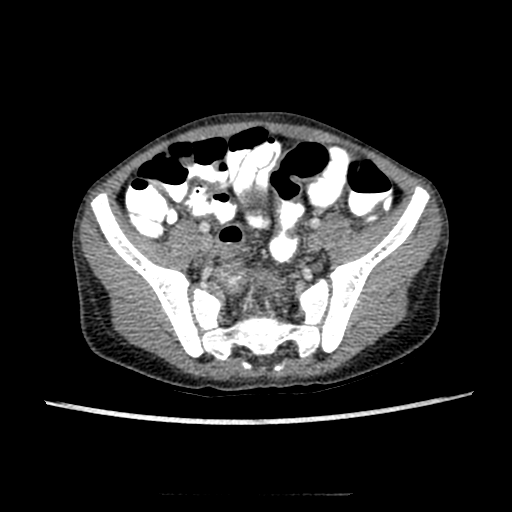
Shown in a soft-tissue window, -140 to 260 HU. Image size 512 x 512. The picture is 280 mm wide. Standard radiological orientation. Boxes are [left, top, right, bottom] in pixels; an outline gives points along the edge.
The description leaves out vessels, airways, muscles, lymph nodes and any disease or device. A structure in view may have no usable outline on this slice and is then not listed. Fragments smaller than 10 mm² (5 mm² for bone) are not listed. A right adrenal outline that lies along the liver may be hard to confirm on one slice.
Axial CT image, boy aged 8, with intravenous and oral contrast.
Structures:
[{"structure": "small intestine", "location": ["outline 273,139 280,142 281,150 271,168 267,183 247,187 240,192 237,197 237,213 233,219 220,224 205,218 190,216 187,198 195,184 207,179 230,155", "outline 263,214 266,214 271,218 270,224 266,229 255,229 245,222 246,216 251,217", "outline 333,145 341,147 347,154 348,164 345,178 333,203 328,207 317,207 310,204 308,201 305,194 305,187 326,168 332,157 330,146"]},
{"structure": "large intestine", "location": ["outline 258,126 281,136 318,142 328,154 327,163 299,192 298,200 305,208 305,217 299,249 292,262 282,263 267,245 273,226 271,182 287,151 286,143 277,137 265,137 230,152 217,162 206,176 191,186 176,221 163,235 151,238 138,232 126,213 125,197 130,177 143,162 172,142 193,142", "outline 225,224 234,224 240,228 245,245 245,285 243,292 235,298 223,296 218,288 218,248 216,235 218,230", "outline 358,157 368,157 390,181 396,191 396,203 392,209 383,216 371,221 364,221 352,211 344,191 344,184 350,170 351,161"]},
{"structure": "urinary bladder", "location": ["outline 249,188 260,188 265,193 265,208 258,213 248,213 242,208 240,194 244,190"]},
{"structure": "bones", "location": ["outline 417,187 429,196 423,210 403,242 367,275 338,345 328,352 323,349 320,339 314,350 303,357 294,339 279,343 270,353 255,353 246,345 233,342 225,359 206,350 195,357 190,355 178,339 153,288 110,245 91,205 99,194 104,193 128,241 153,264 184,275 188,282 186,293 191,318 200,339 205,331 193,311 196,289 205,290 217,299 220,305 216,321 221,329 231,328 250,318 264,317 279,325 303,326 306,313 301,295 324,280 328,288 327,304 319,322 314,324 321,337 333,291 330,274 338,266 359,259 379,244 398,222"]},
{"structure": "skin surface", "location": ["outline 239,112 287,112 317,120 413,170 435,187 445,206 449,235 439,318 433,333 420,347 383,367 337,383 242,391 171,385 116,365 91,350 80,326 72,259 74,221 84,195 113,167 166,134 200,118"]}]